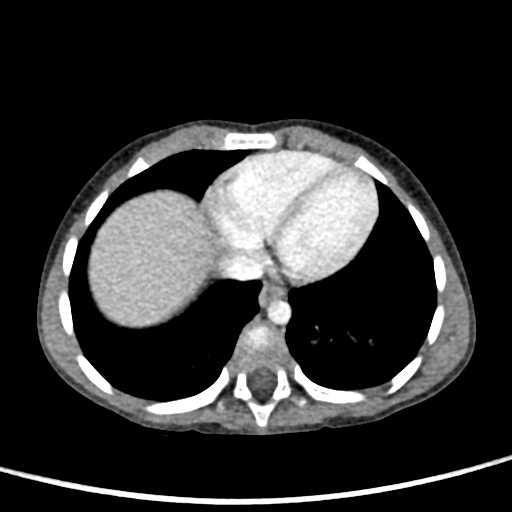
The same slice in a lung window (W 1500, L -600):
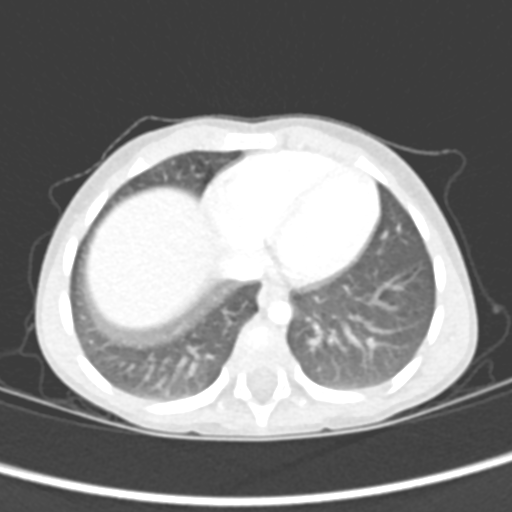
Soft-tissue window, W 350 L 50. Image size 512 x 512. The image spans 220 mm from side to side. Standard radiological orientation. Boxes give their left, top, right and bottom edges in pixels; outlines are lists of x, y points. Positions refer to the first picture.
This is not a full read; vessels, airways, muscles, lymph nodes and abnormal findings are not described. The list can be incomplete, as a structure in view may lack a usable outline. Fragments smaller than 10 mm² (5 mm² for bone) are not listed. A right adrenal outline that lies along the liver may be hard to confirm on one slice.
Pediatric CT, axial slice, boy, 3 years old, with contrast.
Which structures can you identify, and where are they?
Spinal canal: left=250, top=369, right=274, bottom=396. The right lung is at outline (193, 150) (238, 150) (242, 155) (217, 172) (199, 196) (179, 187) (163, 185) (143, 189) (117, 202) (96, 225) (83, 257) (82, 290) (87, 307) (98, 330) (112, 341) (138, 348) (152, 346) (180, 334) (205, 312) (207, 306) (220, 302) (231, 289) (243, 284) (251, 287) (251, 316) (239, 328) (219, 374) (206, 387) (194, 393) (172, 394) (167, 388) (159, 395) (131, 393) (111, 383) (82, 348) (70, 301) (74, 260) (101, 210) (123, 184) (168, 158). Left lung at outline (379, 184) (404, 208) (425, 245) (435, 283) (433, 314) (413, 356) (390, 377) (361, 386) (354, 383) (317, 383) (304, 372) (286, 339) (288, 325) (295, 312) (290, 294) (292, 291) (316, 290) (357, 260) (380, 219) with a hole (313, 321) (320, 324) (324, 336) (312, 352) (307, 340) (315, 335) (311, 327) with a hole (345, 324) (362, 343) (361, 348) (348, 341) (343, 332) with a hole (331, 329) (336, 331) (339, 344) (327, 342) with a hole (367, 337) (378, 343) (371, 356) (365, 343). The heart is at outline (271, 150) (295, 150) (324, 156) (365, 176) (375, 187) (378, 215) (373, 227) (355, 255) (329, 275) (296, 284) (264, 277) (242, 264) (225, 248) (206, 218) (204, 199) (213, 182) (242, 160). The esophagus is at left=259, top=282, right=286, bottom=306. The liver is at outline (159, 190) (170, 190) (191, 198) (199, 206) (207, 226) (224, 251) (208, 283) (179, 314) (146, 327) (118, 325) (102, 313) (92, 295) (89, 284) (91, 249) (101, 227) (117, 209). Skeleton: left=59, top=293, right=72, bottom=333; left=63, top=238, right=76, bottom=274; outline (78, 356) (82, 356) (108, 383) (111, 391) (110, 393) (98, 387) (86, 375) (80, 367); left=85, top=192, right=107, bottom=224; left=130, top=160, right=146, bottom=175; outline (224, 368) (227, 370) (228, 374) (227, 382) (210, 402) (189, 411) (168, 414) (155, 413) (148, 409) (150, 406) (155, 404) (181, 400) (201, 393) (210, 387) (218, 379); left=224, top=134, right=275, bottom=148; left=235, top=374, right=250, bottom=399; left=250, top=403, right=273, bottom=425; left=273, top=370, right=289, bottom=399; outline (296, 366) (299, 367) (301, 372) (310, 381) (318, 386) (331, 390) (354, 392) (361, 395) (362, 398) (357, 401) (342, 403) (316, 399) (295, 378); left=355, top=157, right=386, bottom=183; left=390, top=358, right=420, bottom=392; left=409, top=206, right=428, bottom=239; left=428, top=306, right=443, bottom=343; left=434, top=257, right=445, bottom=290. Outer skin contour at outline (288, 118) (330, 122) (373, 139) (398, 157) (425, 188) (455, 243) (473, 301) (475, 340) (461, 372) (431, 397) (383, 419) (356, 427) (273, 439) (222, 439) (159, 431) (130, 421) (75, 390) (56, 372) (44, 353) (37, 328) (37, 301) (50, 244) (80, 190) (116, 152) (152, 132) (201, 119) (261, 122).